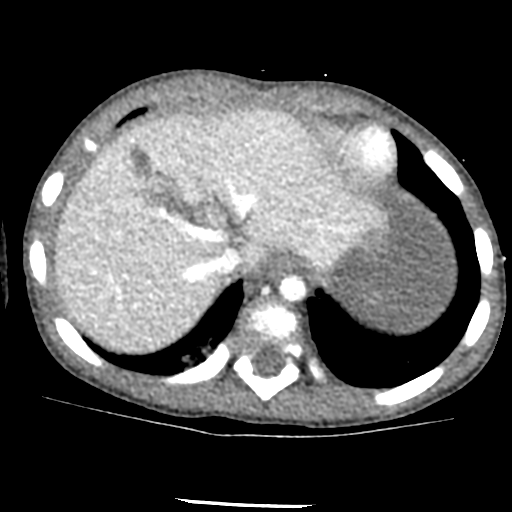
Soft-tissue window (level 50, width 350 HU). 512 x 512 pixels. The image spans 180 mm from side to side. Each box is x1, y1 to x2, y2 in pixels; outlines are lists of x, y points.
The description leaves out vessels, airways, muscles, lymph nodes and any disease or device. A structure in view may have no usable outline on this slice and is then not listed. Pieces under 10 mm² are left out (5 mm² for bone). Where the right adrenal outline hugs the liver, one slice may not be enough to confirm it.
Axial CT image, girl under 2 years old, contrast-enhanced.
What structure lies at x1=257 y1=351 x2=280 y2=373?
Vertebral canal.
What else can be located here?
- Right lung: outline [238, 280, 241, 281, 243, 299, 232, 328, 215, 346, 208, 346, 202, 350, 201, 360, 190, 363, 181, 371, 171, 374, 150, 374, 126, 369, 106, 359, 97, 349, 98, 347, 116, 354, 143, 355, 165, 348, 188, 333, 219, 295]
- Left lung: outline [394, 132, 416, 148, 423, 163, 459, 201, 473, 235, 479, 267, 479, 294, 459, 340, 436, 365, 396, 385, 353, 385, 341, 379, 326, 364, 312, 336, 308, 301, 311, 298, 321, 300, 318, 291, 362, 330, 402, 340, 429, 330, 441, 320, 450, 309, 460, 284, 458, 250, 448, 226, 436, 211, 400, 180]
- Heart: outline [311, 115, 367, 118, 383, 122, 388, 127, 395, 146, 396, 163, 395, 190, 387, 207, 380, 207, 363, 197, 332, 170, 302, 122, 304, 117]
- Esophagus: x1=264 y1=254 x2=295 y2=286
- Liver: outline [210, 109, 265, 109, 290, 114, 300, 123, 330, 171, 358, 196, 385, 210, 388, 218, 367, 229, 323, 275, 317, 275, 297, 253, 272, 251, 231, 280, 191, 328, 171, 344, 143, 354, 110, 351, 73, 321, 60, 295, 55, 271, 55, 240, 64, 206, 93, 159, 114, 140, 158, 118]
- Spleen: x1=365 y1=289 x2=385 y2=305
- Stomach: x1=357 y1=222 x2=388 y2=257
- Bone: x1=29 y1=240 x2=46 y2=283; x1=42 y1=172 x2=63 y2=205; x1=55 y1=318 x2=101 y2=365; x1=85 y1=139 x2=96 y2=150; outline [221, 344, 223, 344, 227, 348, 229, 355, 223, 366, 216, 374, 206, 380, 201, 380, 193, 383, 171, 383, 167, 380, 201, 364]; outline [244, 355, 249, 358, 252, 366, 252, 373, 255, 376, 259, 376, 265, 379, 275, 377, 280, 374, 289, 360, 298, 370, 297, 377, 268, 399, 262, 399, 245, 382, 234, 368, 234, 364]; outline [269, 305, 273, 308, 276, 306, 282, 307, 294, 316, 295, 326, 293, 330, 290, 330, 286, 336, 280, 338, 275, 335, 270, 335, 267, 333, 267, 327, 265, 327, 262, 330, 259, 330, 254, 327, 254, 324, 257, 320, 253, 319, 252, 315, 256, 311, 260, 312, 265, 310]; x1=285 y1=344 x2=300 y2=356; outline [436, 368, 441, 368, 442, 373, 429, 387, 422, 392, 402, 402, 391, 405, 380, 404, 377, 402, 376, 396, 379, 393, 383, 393, 401, 386]; x1=425 y1=150 x2=463 y2=194; x1=464 y1=300 x2=490 y2=345; x1=474 y1=228 x2=493 y2=274
- Body surface (skin): outline [183, 69, 209, 69, 276, 80, 321, 80, 359, 88, 396, 107, 455, 157, 475, 186, 510, 267, 510, 275, 506, 275, 510, 306, 487, 359, 468, 382, 425, 409, 390, 421, 332, 429, 280, 428, 220, 419, 181, 418, 150, 411, 93, 387, 54, 358, 38, 331, 18, 276, 11, 269, 1, 269, 1, 244, 9, 245, 17, 238, 47, 166, 70, 133, 92, 110, 138, 80]